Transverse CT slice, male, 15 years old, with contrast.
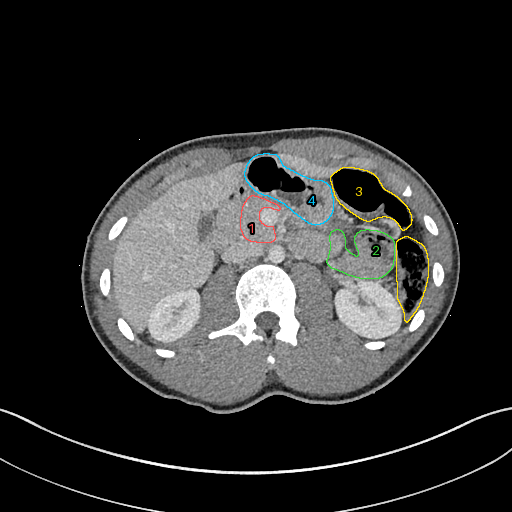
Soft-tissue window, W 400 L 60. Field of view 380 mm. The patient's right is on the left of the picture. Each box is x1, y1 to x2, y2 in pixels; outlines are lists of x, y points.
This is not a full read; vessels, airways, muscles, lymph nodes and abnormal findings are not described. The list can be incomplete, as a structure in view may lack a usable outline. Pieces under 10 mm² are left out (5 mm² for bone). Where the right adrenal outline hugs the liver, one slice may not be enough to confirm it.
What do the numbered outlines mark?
1: pancreas
2: small intestine
3: large intestine
4: stomach
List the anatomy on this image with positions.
- Spinal canal: x1=256 y1=311 x2=277 y2=329
- Liver: outline [235, 163, 243, 163, 237, 183, 216, 207, 202, 209, 192, 226, 193, 238, 213, 258, 211, 271, 200, 285, 175, 289, 159, 297, 149, 309, 144, 328, 137, 332, 122, 316, 114, 294, 113, 264, 120, 238, 132, 220, 174, 184]; outline [281, 153, 297, 156, 335, 169, 325, 177, 311, 177, 288, 166, 281, 158]
- Gallbladder: x1=194 y1=210 x2=214 y2=244
- Stomach: outline [263, 153, 276, 154, 287, 168, 308, 178, 322, 180, 330, 186, 333, 210, 326, 221, 315, 225, 308, 223, 283, 203, 258, 193, 249, 185, 244, 176, 246, 165, 253, 156]
- Pancreas: x1=240 y1=195 x2=280 y2=242
- Duodenum: outline [242, 180, 250, 189, 250, 191, 241, 204, 239, 212, 238, 226, 241, 234, 239, 238, 222, 253, 217, 254, 209, 246, 209, 240, 217, 224, 218, 212, 224, 200]; x1=283 y1=229 x2=328 y2=263
- Small intestine: outline [335, 229, 343, 232, 345, 247, 356, 256, 358, 251, 354, 236, 360, 230, 377, 230, 390, 236, 394, 241, 394, 260, 391, 269, 379, 278, 359, 278, 331, 268, 326, 260, 330, 249, 329, 235]
- Large intestine: outline [342, 167, 354, 167, 373, 173, 386, 190, 397, 196, 407, 206, 411, 214, 411, 224, 402, 230, 389, 217, 383, 216, 366, 221, 346, 209, 336, 199, 330, 181, 330, 176]; x1=396 y1=236 x2=428 y2=322
- Right kidney: x1=148 y1=289 x2=200 y2=343
- Left kidney: outline [360, 281, 371, 281, 381, 285, 396, 300, 402, 313, 402, 320, 399, 328, 392, 334, 378, 339, 363, 337, 345, 326, 339, 319, 334, 306, 336, 292, 341, 288, 355, 288]
- Bones: x1=100 y1=269 x2=110 y2=295; outline [122, 217, 125, 217, 127, 219, 124, 226, 114, 238, 110, 239, 108, 235, 112, 226]; outline [120, 318, 129, 326, 132, 331, 134, 336, 132, 340, 128, 339, 120, 331, 118, 327, 118, 320]; x1=156 y1=349 x2=174 y2=357; outline [263, 264, 280, 268, 294, 286, 294, 316, 299, 324, 296, 344, 276, 338, 280, 330, 279, 316, 269, 310, 261, 311, 253, 319, 256, 327, 252, 332, 261, 339, 252, 340, 246, 345, 237, 336, 231, 334, 210, 338, 208, 336, 210, 333, 221, 330, 238, 319, 239, 307, 235, 293, 238, 282, 248, 270]; x1=266 y1=357 x2=273 y2=365; x1=365 y1=341 x2=384 y2=349; x1=403 y1=186 x2=411 y2=196; outline [420, 310, 423, 310, 424, 318, 422, 322, 414, 330, 411, 331, 409, 329, 409, 326, 414, 316]; x1=424 y1=216 x2=438 y2=235; x1=432 y1=263 x2=443 y2=286
- Skin surface: outline [287, 128, 331, 128, 361, 136, 398, 156, 424, 179, 447, 212, 457, 239, 459, 273, 449, 311, 430, 341, 396, 377, 359, 399, 344, 403, 310, 403, 285, 395, 272, 395, 244, 409, 218, 413, 159, 395, 129, 375, 107, 352, 92, 329, 84, 306, 81, 281, 90, 231, 122, 183, 164, 150, 204, 136]